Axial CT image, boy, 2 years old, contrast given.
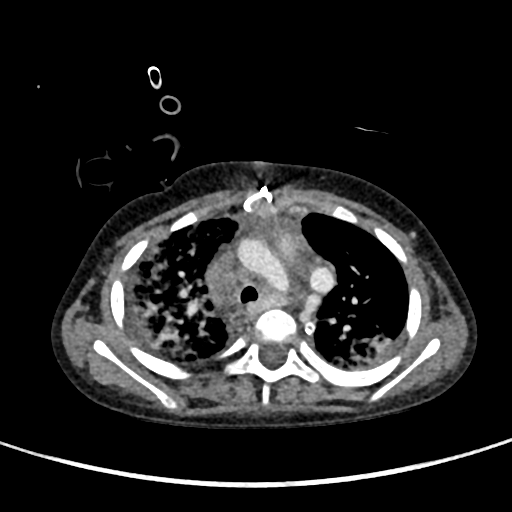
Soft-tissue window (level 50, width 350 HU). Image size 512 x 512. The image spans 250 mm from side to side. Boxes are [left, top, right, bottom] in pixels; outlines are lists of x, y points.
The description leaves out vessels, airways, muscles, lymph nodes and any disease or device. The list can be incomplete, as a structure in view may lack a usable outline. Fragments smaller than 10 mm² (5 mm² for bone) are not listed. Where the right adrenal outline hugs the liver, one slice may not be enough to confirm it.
Structures:
The spinal canal is at [260, 343, 284, 367]. The right lung is at outline 219,218 228,218 236,224 233,236 218,247 201,275 189,278 182,269 168,260 165,253 165,243 174,232 184,228 195,227 206,220; [183, 318, 226, 357]; 9.0 cm². Left lung: outline 309,214 323,214 365,231 395,258 407,286 405,321 397,335 390,337 376,333 352,337 348,348 341,353 327,355 318,349 315,340 318,324 322,321 330,325 337,322 334,316 320,318 318,313 324,299 338,282 335,266 311,246 302,231 302,221 with a hole 346,323 351,326 351,334 342,341 338,336; 21.6 cm². Thymus: [245, 216, 299, 240]; 2.3 cm². Esophagus: [228, 310, 254, 327]. Bones at outline 96,340 103,342 116,358 127,368 166,395 167,397 165,401 167,405 163,403 157,395 148,387 130,375 115,362 98,353 93,347; [110, 281, 123, 326]; [122, 241, 147, 269]; outline 132,348 136,348 151,356 172,364 181,372 185,373 186,376 182,378 173,378 160,374 150,369 145,366 133,354 131,350; [171, 213, 196, 230]; [223, 338, 244, 355]; outline 253,344 257,346 258,361 266,369 273,371 280,368 286,362 288,353 292,349 297,357 317,375 317,379 315,381 310,381 297,374 291,373 273,381 266,381 259,375 252,372 230,372 228,367 241,359; [256, 310, 295, 340]; outline 302,342 304,342 321,360 332,367 343,371 351,372 373,369 396,357 399,358 399,361 387,375 378,381 368,385 342,386 328,380 309,362 300,350; [333, 207, 355, 221]; outline 435,338 439,341 439,346 434,353 413,367 401,379 379,397 375,399 372,398 381,388 406,370 419,357 426,346; outline 377,228 389,235 398,244 405,256 404,261 394,254 379,239 375,232; [407, 289, 421, 336]. Skin surface at outline 232,160 283,162 301,168 344,172 382,188 414,213 431,233 453,269 471,306 477,331 469,364 446,391 413,409 364,421 291,429 206,429 127,417 98,405 76,388 54,353 52,322 64,291 98,231 125,204 167,188 184,172 204,164.